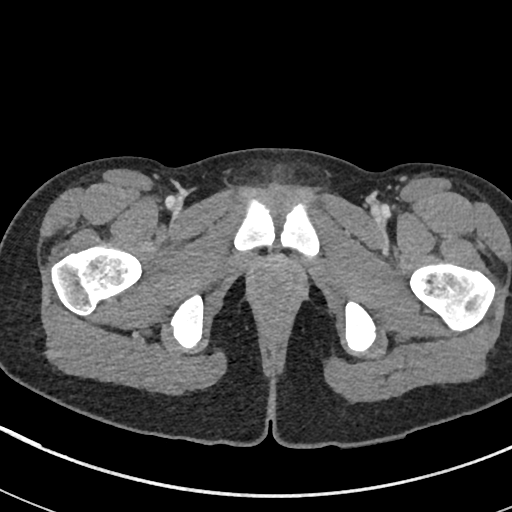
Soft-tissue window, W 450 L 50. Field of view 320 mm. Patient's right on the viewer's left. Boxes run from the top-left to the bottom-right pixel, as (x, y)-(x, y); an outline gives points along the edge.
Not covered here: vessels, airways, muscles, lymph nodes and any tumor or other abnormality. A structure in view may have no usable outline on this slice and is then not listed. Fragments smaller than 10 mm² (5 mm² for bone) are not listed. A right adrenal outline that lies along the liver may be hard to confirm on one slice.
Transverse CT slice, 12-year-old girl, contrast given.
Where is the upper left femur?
Outline (432, 263) (474, 268) (494, 285) (495, 292) (491, 304) (473, 327) (460, 332) (453, 331) (436, 311) (412, 291) (409, 279) (413, 270).
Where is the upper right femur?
Outline (93, 246) (123, 250) (135, 256) (141, 264) (141, 275) (127, 288) (101, 299) (89, 314) (79, 315) (68, 309) (60, 300) (52, 282) (51, 269) (68, 254).
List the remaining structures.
Remaining bones: (171, 295)-(203, 348); (234, 200)-(274, 250); (280, 204)-(319, 256); (345, 301)-(375, 351)
Body surface (skin): outline (251, 148) (311, 150) (369, 170) (383, 170) (413, 162) (442, 164) (475, 174) (510, 196) (510, 401) (399, 439) (361, 447) (295, 449) (272, 439) (245, 447) (230, 447) (136, 435) (108, 427) (27, 391) (1, 372) (1, 234) (23, 204) (44, 183) (69, 168) (101, 158) (136, 156) (168, 165) (183, 165)